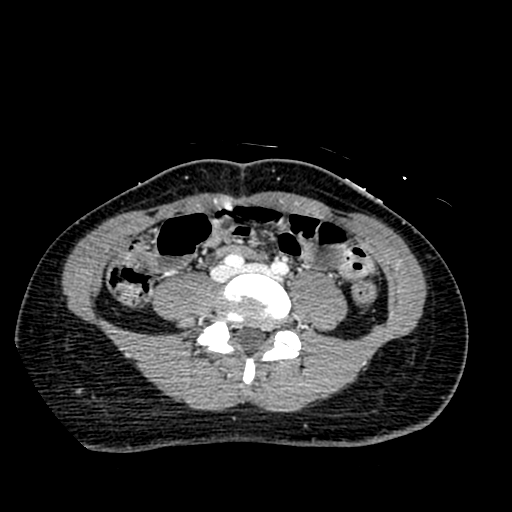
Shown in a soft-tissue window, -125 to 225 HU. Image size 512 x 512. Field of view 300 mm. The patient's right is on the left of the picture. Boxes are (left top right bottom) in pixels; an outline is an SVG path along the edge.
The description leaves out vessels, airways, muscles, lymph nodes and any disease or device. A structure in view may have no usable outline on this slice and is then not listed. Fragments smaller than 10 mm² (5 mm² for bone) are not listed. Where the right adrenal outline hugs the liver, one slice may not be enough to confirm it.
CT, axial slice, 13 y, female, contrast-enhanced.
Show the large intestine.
Outline M150 226L155 227L153 254L165 267V272L153 285L146 307H128L117 301L108 291L105 283L106 269L109 262L123 248L130 237Z; (350 279 377 307).
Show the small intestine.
Outline M232 205L280 208L337 224L361 242L374 260L376 272L350 283L338 269L322 271L289 254L279 255L276 230L256 226L255 235L232 237L230 242L265 252L266 261L249 259L237 253H227L218 260L215 249L203 246L186 267L164 276L167 267L155 254V234L161 220Z.
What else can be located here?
- Skeleton: (198 321 233 353); outline M259 274L269 276L282 287L290 301V308L287 314L278 319L273 317L251 320L243 319L240 321L227 319V298L224 295L223 289L237 278Z; (243 358 255 383); (262 330 301 360)
- Outer skin contour: outline M202 158L236 162L289 158L316 164L377 197L411 223L435 247L461 293L467 313L469 341L459 384L446 407L431 423L408 435L365 447H291L225 442L165 447L138 453L93 451L66 428L34 384L15 341L20 303L38 261L65 228L93 208L171 166Z